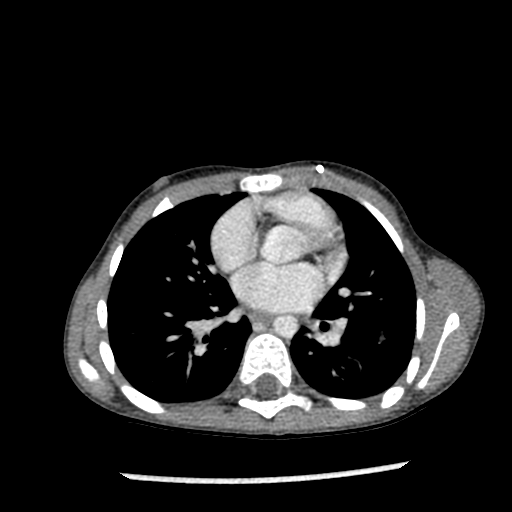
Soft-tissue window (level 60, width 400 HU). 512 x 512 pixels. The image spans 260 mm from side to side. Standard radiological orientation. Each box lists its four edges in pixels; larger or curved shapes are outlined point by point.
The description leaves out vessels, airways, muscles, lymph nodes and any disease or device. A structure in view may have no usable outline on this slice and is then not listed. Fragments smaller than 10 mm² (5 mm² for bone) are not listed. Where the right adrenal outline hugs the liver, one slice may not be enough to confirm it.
Axial CT image, female, 7 years old, with intravenous and oral contrast.
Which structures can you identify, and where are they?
The right lung is at outline (235, 191) (244, 195) (216, 221) (211, 231) (210, 248) (215, 265) (227, 280) (236, 300) (225, 318) (233, 322) (244, 316) (251, 325) (239, 367) (228, 386) (209, 399) (186, 403) (158, 401) (131, 385) (114, 359) (107, 329) (107, 297) (111, 281) (128, 242) (147, 221) (196, 196). Right nipple region: left=153, top=177, right=169, bottom=191. The heart is at outline (292, 190) (320, 198) (335, 213) (343, 231) (345, 267) (310, 309) (288, 314) (259, 311) (238, 298) (219, 270) (211, 248) (212, 233) (222, 215) (238, 202) (260, 194). The spinal canal is at left=255, top=375, right=279, bottom=397. Esophagus at left=255, top=313, right=271, bottom=326. Left lung at outline (323, 192) (352, 200) (375, 219) (399, 253) (413, 284) (415, 323) (409, 358) (392, 382) (379, 391) (367, 392) (353, 386) (337, 389) (333, 380) (346, 380) (337, 368) (347, 370) (337, 361) (329, 364) (327, 386) (316, 387) (306, 380) (292, 357) (290, 348) (296, 336) (312, 340) (324, 350) (342, 345) (350, 318) (339, 315) (329, 319) (315, 313) (332, 290) (345, 302) (348, 313) (354, 310) (355, 298) (373, 296) (379, 302) (385, 299) (370, 289) (337, 285) (352, 257) (351, 242) (344, 220) (322, 195) with a hole (379, 329) (383, 329) (388, 338) (378, 345) (375, 339) with a hole (343, 353) (362, 362) (364, 369) (361, 375) (357, 365) (347, 360). Bones: left=79, top=360, right=98, bottom=380; left=97, top=300, right=107, bottom=327; left=99, top=342, right=114, bottom=373; left=109, top=245, right=122, bottom=275; outline (124, 385) (133, 388) (155, 401) (163, 411) (159, 413) (153, 413) (137, 406) (122, 391) (122, 386); left=153, top=197, right=172, bottom=215; outline (288, 393) (300, 396) (304, 398) (306, 402) (310, 402) (309, 408) (306, 409) (302, 406) (293, 404) (283, 407) (268, 418) (257, 411) (245, 407) (239, 403) (239, 401) (243, 398) (259, 402) (276, 400) (285, 396); left=240, top=334, right=291, bottom=386; left=241, top=174, right=281, bottom=192; left=330, top=398, right=364, bottom=410; outline (365, 201) (376, 208) (393, 227) (401, 240) (401, 250) (398, 248) (378, 219) (363, 203); left=381, top=386, right=403, bottom=408; left=407, top=357, right=419, bottom=382; left=417, top=299, right=425, bottom=338; outline (451, 313) (457, 314) (459, 318) (459, 325) (446, 336) (441, 345) (438, 358) (426, 384) (421, 388) (418, 386) (418, 383) (427, 373) (434, 359) (434, 355) (442, 336) (446, 320). Skin surface: outline (299, 160) (343, 164) (378, 180) (397, 199) (418, 234) (474, 279) (483, 298) (483, 322) (473, 353) (454, 383) (411, 415) (389, 425) (315, 437) (229, 437) (162, 429) (108, 411) (84, 395) (72, 380) (64, 359) (66, 317) (80, 280) (129, 203) (158, 179) (188, 168) (206, 165) (258, 167).